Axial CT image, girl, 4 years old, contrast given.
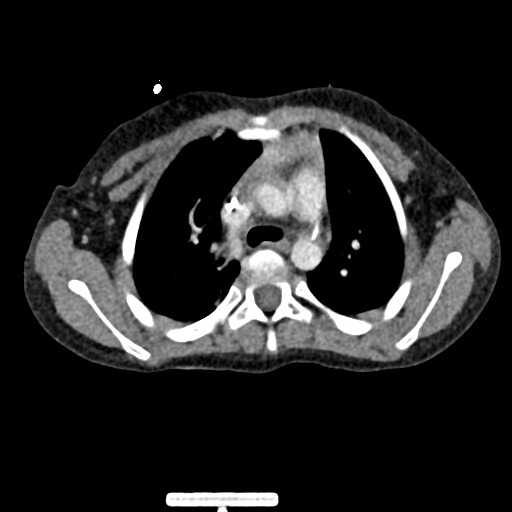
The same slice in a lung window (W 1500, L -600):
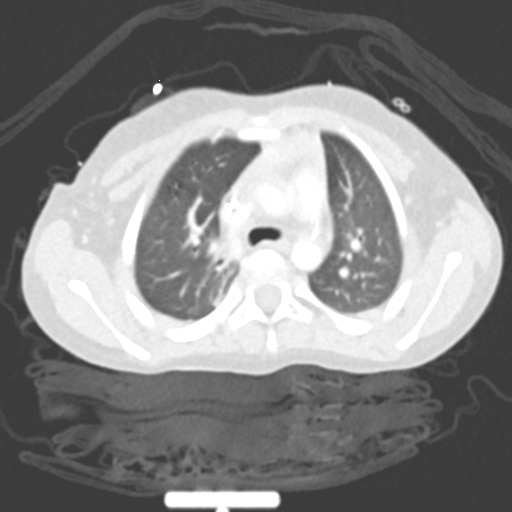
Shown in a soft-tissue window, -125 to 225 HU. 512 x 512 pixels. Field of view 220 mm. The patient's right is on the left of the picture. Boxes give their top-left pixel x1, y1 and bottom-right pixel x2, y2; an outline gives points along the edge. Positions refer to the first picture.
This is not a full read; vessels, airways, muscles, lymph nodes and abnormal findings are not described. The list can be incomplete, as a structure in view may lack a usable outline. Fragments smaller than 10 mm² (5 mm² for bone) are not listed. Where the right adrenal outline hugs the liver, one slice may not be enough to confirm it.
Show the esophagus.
At x1=262 y1=238 x2=291 y2=253.
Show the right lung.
Outline [225, 135, 256, 141, 260, 145, 259, 153, 223, 197, 219, 209, 219, 236, 209, 247, 214, 262, 220, 258, 227, 263, 233, 262, 238, 271, 227, 290, 215, 299, 209, 313, 195, 320, 176, 319, 154, 310, 140, 295, 134, 278, 138, 232, 162, 176, 182, 150, 198, 140, 207, 138, 214, 141] with a hole [192, 223, 202, 229, 197, 244, 189, 239].
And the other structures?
- Thymus: outline [307, 130, 314, 132, 317, 136, 323, 159, 323, 169, 311, 159, 294, 159, 257, 177, 246, 186, 240, 195, 231, 194, 233, 188, 244, 173, 263, 154, 266, 145, 284, 136]
- Heart: outline [295, 161, 311, 162, 319, 170, 331, 228, 331, 238, 326, 249, 318, 240, 300, 233, 298, 223, 256, 215, 246, 203, 245, 191, 253, 182]
- Vertebral canal: outline [265, 285, 274, 286, 278, 288, 280, 291, 280, 301, 278, 305, 272, 310, 264, 310, 260, 308, 257, 305, 254, 297, 254, 292]
- Left lung: outline [325, 132, 336, 134, 354, 146, 377, 177, 391, 207, 401, 249, 401, 269, 393, 290, 378, 305, 359, 311, 341, 311, 324, 302, 311, 289, 308, 280, 309, 274, 324, 261, 334, 241, 334, 220, 328, 202, 326, 156, 321, 136] with a hole [346, 171, 353, 194, 347, 210, 343, 208, 347, 201, 343, 190, 347, 186] with a hole [357, 227, 364, 230, 360, 237, 362, 249, 353, 252, 348, 262, 339, 253, 349, 250, 345, 234, 348, 231, 353, 233] with a hole [343, 265, 350, 270, 346, 279, 337, 272]
- Bone: outline [71, 280, 78, 280, 85, 284, 93, 302, 100, 312, 110, 324, 125, 338, 139, 346, 149, 354, 149, 356, 146, 359, 142, 359, 124, 348, 120, 340, 99, 316, 92, 305, 84, 297, 70, 289, 68, 283]; outline [141, 201, 143, 201, 142, 209, 135, 235, 133, 252, 129, 262, 127, 262, 124, 259, 123, 255, 123, 242, 126, 230, 132, 216, 138, 204]; x1=126 y1=294 x2=153 y2=326; outline [232, 286, 238, 289, 240, 298, 225, 317, 223, 319, 219, 319, 214, 324, 210, 331, 195, 339, 186, 341, 177, 341, 167, 335, 167, 333, 170, 330, 183, 328, 211, 314, 225, 299]; outline [252, 286, 253, 287, 251, 292, 254, 303, 262, 312, 266, 320, 263, 321, 253, 318, 233, 329, 230, 326, 229, 318, 245, 301, 246, 290]; x1=240 y1=128 x2=277 y2=138; x1=249 y1=250 x2=282 y2=272; x1=268 y1=332 x2=275 y2=350; outline [279, 282, 285, 282, 288, 284, 291, 296, 311, 314, 308, 321, 305, 319, 295, 319, 286, 315, 276, 320, 272, 319, 282, 300, 282, 289, 278, 284]; outline [301, 281, 305, 283, 310, 293, 322, 307, 296, 293, 296, 288]; x1=327 y1=310 x2=370 y2=334; outline [347, 132, 356, 137, 367, 146, 389, 178, 403, 211, 405, 220, 404, 232, 402, 232, 396, 210, 384, 182, 366, 155, 347, 134]; x1=384 y1=282 x2=410 y2=319; outline [452, 252, 458, 252, 461, 255, 460, 262, 448, 274, 441, 287, 437, 299, 419, 327, 415, 339, 406, 347, 399, 348, 396, 344, 418, 323, 435, 295, 441, 281, 446, 258]
- Body surface (skin): outline [312, 86, 353, 90, 400, 116, 465, 177, 487, 211, 499, 240, 499, 271, 485, 306, 458, 339, 430, 359, 381, 371, 348, 371, 308, 363, 261, 373, 206, 369, 128, 371, 95, 363, 73, 353, 38, 322, 24, 291, 24, 260, 34, 229, 50, 197, 60, 187, 76, 180, 94, 151, 117, 126, 186, 92, 215, 90, 257, 97]